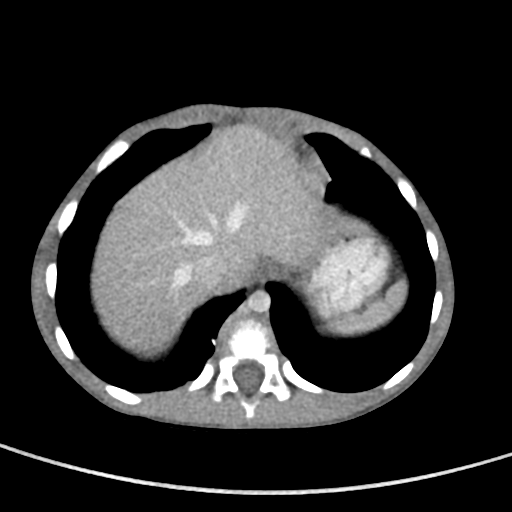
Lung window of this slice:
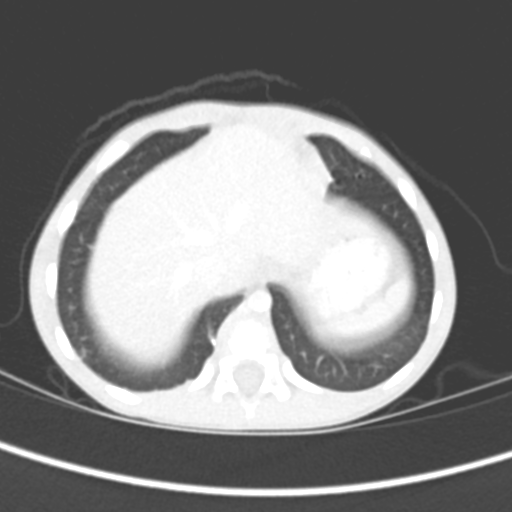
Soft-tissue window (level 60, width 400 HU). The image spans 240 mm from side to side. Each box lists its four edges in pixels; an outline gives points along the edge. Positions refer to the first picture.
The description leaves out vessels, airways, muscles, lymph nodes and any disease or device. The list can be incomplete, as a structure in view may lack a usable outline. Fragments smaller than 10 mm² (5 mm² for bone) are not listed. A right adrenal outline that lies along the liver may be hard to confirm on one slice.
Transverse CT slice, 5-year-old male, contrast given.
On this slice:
Spinal canal: outline (243, 361) (253, 361) (259, 364) (264, 373) (264, 377) (260, 385) (252, 391) (241, 390) (233, 377) (234, 368)
Right lung: outline (204, 127) (208, 128) (204, 135) (143, 174) (108, 207) (89, 247) (91, 253) (83, 290) (85, 310) (107, 352) (137, 369) (152, 370) (163, 368) (177, 356) (192, 324) (205, 306) (237, 295) (241, 298) (223, 318) (215, 333) (208, 334) (212, 351) (194, 377) (164, 389) (138, 391) (122, 387) (91, 369) (72, 346) (64, 330) (57, 298) (62, 242) (94, 183) (142, 139) (161, 130) (183, 132)
Left lung: outline (314, 135) (334, 138) (388, 179) (415, 215) (433, 267) (431, 310) (427, 331) (419, 348) (386, 379) (356, 391) (324, 387) (303, 377) (294, 368) (282, 350) (272, 324) (269, 285) (274, 284) (285, 291) (307, 331) (319, 344) (347, 353) (371, 346) (398, 327) (410, 309) (414, 282) (404, 248) (394, 235) (367, 211) (343, 197) (330, 194) (334, 178) (318, 149) (309, 140)
Heart: outline (294, 150) (300, 150) (307, 153) (316, 164) (319, 170) (322, 188) (321, 195) (319, 197) (310, 187) (306, 179) (302, 163)
Esophagus: left=252, top=259, right=275, bottom=280
Liver: outline (236, 121) (260, 126) (279, 136) (295, 154) (314, 195) (336, 212) (358, 220) (372, 231) (337, 233) (305, 269) (290, 267) (269, 256) (262, 257) (241, 285) (194, 309) (166, 351) (153, 358) (137, 356) (110, 338) (92, 304) (91, 265) (102, 228) (115, 204) (126, 193) (167, 163) (201, 144) (217, 126)
Spleen: outline (404, 277) (406, 279) (406, 290) (403, 302) (401, 306) (381, 324) (363, 332) (349, 334) (336, 333) (326, 326) (328, 323) (347, 314) (360, 314) (370, 304) (380, 300) (394, 283)
Stomach: outline (343, 232) (373, 232) (379, 235) (391, 250) (393, 272) (379, 297) (362, 311) (348, 311) (335, 319) (322, 321) (305, 295) (302, 273) (313, 264) (325, 246)
Skeleton: left=46, top=265, right=55, bottom=294; left=56, top=329, right=72, bottom=357; left=58, top=203, right=76, bottom=230; left=98, top=142, right=126, bottom=169; left=107, top=386, right=138, bottom=403; left=190, top=365, right=213, bottom=389; outline (245, 323) (256, 324) (264, 330) (267, 340) (266, 351) (276, 358) (280, 371) (283, 365) (288, 363) (301, 378) (319, 390) (317, 392) (307, 391) (284, 377) (283, 382) (289, 394) (287, 398) (280, 400) (272, 392) (264, 392) (260, 388) (265, 377) (264, 366) (255, 359) (243, 358) (233, 366) (231, 371) (236, 389) (226, 391) (219, 399) (215, 399) (214, 394) (220, 373) (220, 362) (232, 353) (230, 340); left=244, top=404, right=253, bottom=416; left=386, top=365, right=411, bottom=387; left=399, top=181, right=415, bottom=204; left=427, top=233, right=437, bottom=256; left=432, top=293, right=441, bottom=319
Outer skin contour: outline (202, 103) (293, 108) (353, 130) (372, 143) (400, 171) (425, 205) (439, 230) (449, 259) (453, 283) (451, 317) (441, 343) (424, 369) (406, 388) (382, 405) (358, 417) (317, 427) (238, 431) (173, 428) (105, 405) (76, 381) (49, 349) (32, 306) (31, 274) (38, 245) (52, 216) (99, 154) (117, 136) (172, 110)